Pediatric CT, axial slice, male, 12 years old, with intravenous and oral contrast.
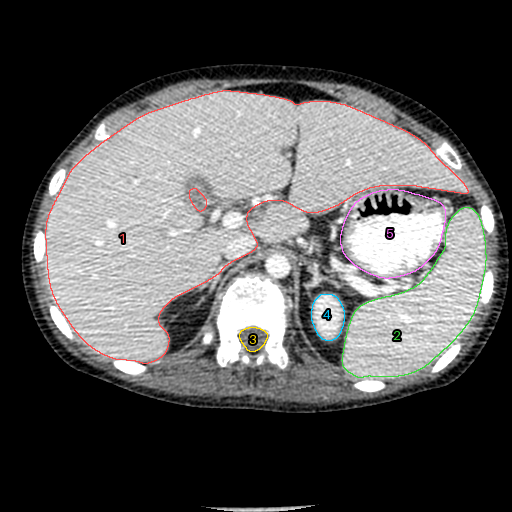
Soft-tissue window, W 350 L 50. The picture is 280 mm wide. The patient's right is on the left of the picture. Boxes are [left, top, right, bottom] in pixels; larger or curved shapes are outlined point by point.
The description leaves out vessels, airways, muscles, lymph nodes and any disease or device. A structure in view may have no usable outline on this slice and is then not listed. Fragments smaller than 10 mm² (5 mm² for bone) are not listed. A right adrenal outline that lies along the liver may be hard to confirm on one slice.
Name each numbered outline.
1: liver
2: spleen
3: spinal canal
4: left kidney
5: stomach
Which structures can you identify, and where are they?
[{"structure": "spinal canal", "location": ["[239, 327, 267, 351]"]},
{"structure": "liver", "location": ["outline 222,90 275,96 295,104 330,101 360,110 424,142 464,183 468,192 415,185 380,185 318,212 303,211 282,200 264,201 253,207 246,217 257,242 255,249 229,263 207,281 176,296 160,312 159,324 169,337 167,349 161,357 142,363 104,355 78,335 52,294 45,239 46,221 52,205 71,169 121,128 148,112 with a hole 193,188 206,200 200,211 189,197"]},
{"structure": "gallbladder", "location": ["[190, 189, 205, 210]"]},
{"structure": "spleen", "location": ["outline 463,207 472,208 479,216 486,254 479,298 468,323 446,348 414,372 363,377 348,372 341,360 354,311 368,301 403,292 418,284 444,249 449,220"]},
{"structure": "stomach", "location": ["outline 387,189 404,190 440,202 445,209 445,222 436,251 421,267 404,275 384,278 354,265 342,251 340,234 344,220 356,201 372,192"]},
{"structure": "left kidney", "location": ["[311, 294, 344, 340]"]},
{"structure": "bones", "location": ["[34, 233, 44, 259]", "[50, 170, 65, 193]", "[50, 307, 71, 336]", "[96, 126, 106, 139]", "[115, 361, 143, 373]", "outline 254,277 263,281 269,280 283,297 284,333 281,345 287,356 284,366 270,360 266,350 269,334 255,325 244,327 237,332 240,347 235,360 223,365 218,361 217,354 221,342 218,315 222,302 239,280", "[357, 380, 382, 391]", "[433, 345, 459, 371]", "[437, 144, 460, 168]", "[481, 206, 493, 230]", "[481, 272, 493, 302]"]},
{"structure": "skin surface", "location": ["outline 219,64 307,66 360,76 421,103 459,137 493,191 510,235 509,292 487,342 459,377 441,387 394,401 339,411 284,413 191,407 146,397 87,375 67,364 52,349 34,319 22,279 24,227 42,178 86,123 121,93 157,76"]}]